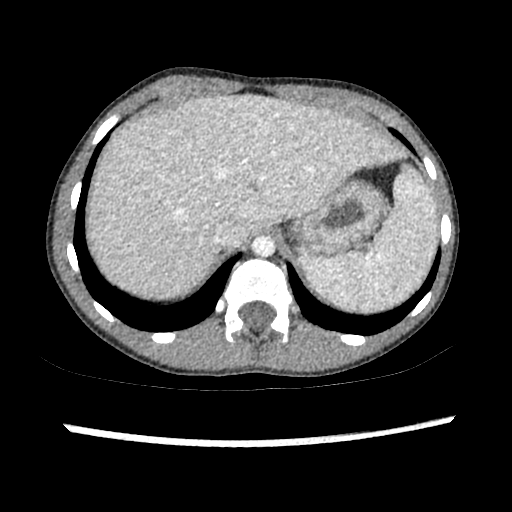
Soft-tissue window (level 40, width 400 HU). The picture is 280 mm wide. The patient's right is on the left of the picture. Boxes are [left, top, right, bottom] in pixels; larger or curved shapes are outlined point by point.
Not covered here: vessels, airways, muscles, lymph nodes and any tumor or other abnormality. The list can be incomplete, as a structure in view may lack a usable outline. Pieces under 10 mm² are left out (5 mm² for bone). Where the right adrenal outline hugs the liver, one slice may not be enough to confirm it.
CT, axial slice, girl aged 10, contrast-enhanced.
Structures:
The spinal canal is at outline 252,300 261,300 270,304 277,313 269,325 263,329 256,331 250,329 242,321 238,314 240,308 245,303. Right lung at outline 98,147 100,148 89,176 83,206 83,239 91,263 112,290 144,306 173,306 191,298 225,262 235,259 211,312 196,323 170,331 149,331 129,325 97,301 86,286 74,246 74,229 82,183. Left lung at outline 435,263 435,275 431,286 425,294 397,322 368,335 329,329 311,321 302,312 296,300 289,275 289,268 292,268 303,287 321,305 346,316 369,318 391,312 408,301 423,286. Liver: outline 240,95 291,100 342,112 385,136 404,156 398,161 355,171 316,209 265,227 238,247 220,254 199,282 178,298 151,299 117,286 96,264 86,231 90,188 106,144 125,123 182,102. Spleen: outline 404,162 412,165 424,179 439,215 439,236 427,274 407,299 389,309 373,313 340,309 312,288 298,264 298,257 316,254 330,258 350,250 360,253 395,205 392,187. The stomach is at outline 352,179 368,182 388,200 385,215 376,222 369,235 330,256 294,245 288,236 289,223 318,210 342,183. The bones are at [67, 244, 77, 270]; [70, 182, 81, 208]; [92, 116, 117, 143]; [93, 302, 113, 321]; [152, 333, 174, 343]; [216, 300, 223, 311]; outline 255,259 273,264 284,275 287,291 291,297 287,312 286,341 282,341 284,334 271,326 277,315 276,309 261,299 247,301 238,308 237,313 243,323 242,326 239,330 231,333 232,341 226,339 225,315 228,303 224,295 225,292 234,271 245,262; [340, 334, 365, 346]; [411, 293, 431, 315]; [424, 157, 436, 179]; [441, 214, 451, 243]. Skin surface: outline 176,67 210,68 249,76 349,82 383,96 412,120 435,149 447,171 459,226 455,259 445,292 434,312 416,331 379,357 333,375 297,378 249,373 211,377 178,375 146,365 104,341 81,320 58,286 48,261 46,229 56,183 82,137 112,101 148,76.